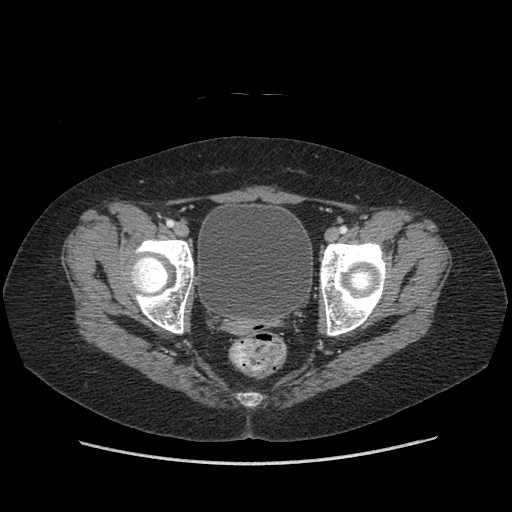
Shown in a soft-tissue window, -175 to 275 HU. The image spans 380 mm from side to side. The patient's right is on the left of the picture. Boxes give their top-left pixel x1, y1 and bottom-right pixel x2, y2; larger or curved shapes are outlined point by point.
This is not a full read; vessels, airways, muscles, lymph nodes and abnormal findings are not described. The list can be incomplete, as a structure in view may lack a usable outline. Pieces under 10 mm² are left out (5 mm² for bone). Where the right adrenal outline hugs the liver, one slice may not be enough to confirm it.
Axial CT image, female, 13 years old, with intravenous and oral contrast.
Structures:
- Right femoral head: x1=131 y1=257 x2=166 y2=293
- Urinary bladder: outline [242, 203, 279, 206, 296, 217, 308, 234, 312, 256, 309, 293, 297, 308, 281, 317, 223, 317, 210, 311, 200, 297, 198, 239, 202, 224, 218, 206]
- Rectum: x1=229 y1=331 x2=286 y2=379
- Left femoral head: x1=351 y1=271 x2=370 y2=290
- Other bones: outline [146, 240, 181, 240, 187, 244, 189, 249, 193, 263, 189, 286, 191, 290, 185, 299, 183, 329, 179, 333, 166, 329, 150, 319, 142, 311, 136, 298, 137, 295, 157, 296, 165, 290, 173, 288, 177, 279, 176, 267, 163, 254, 137, 251]; x1=237 y1=392 x2=261 y2=405; outline [338, 243, 378, 245, 384, 262, 385, 276, 379, 299, 367, 317, 354, 328, 331, 335, 328, 333, 321, 268, 327, 247] with a hole [356, 270, 366, 271, 370, 275, 371, 283, 366, 290, 361, 291, 351, 285, 350, 277]
- Outer skin contour: outline [230, 136, 285, 138, 334, 148, 406, 176, 458, 208, 475, 225, 491, 249, 507, 294, 499, 332, 485, 365, 456, 385, 374, 423, 329, 437, 288, 443, 259, 439, 185, 441, 146, 433, 83, 407, 35, 375, 18, 349, 2, 287, 22, 241, 39, 216, 64, 192, 103, 170, 191, 142]